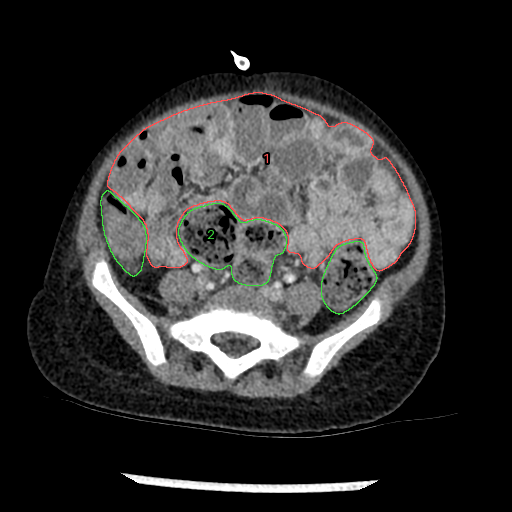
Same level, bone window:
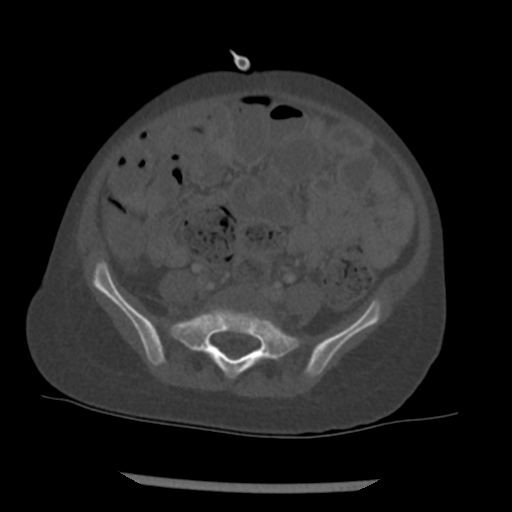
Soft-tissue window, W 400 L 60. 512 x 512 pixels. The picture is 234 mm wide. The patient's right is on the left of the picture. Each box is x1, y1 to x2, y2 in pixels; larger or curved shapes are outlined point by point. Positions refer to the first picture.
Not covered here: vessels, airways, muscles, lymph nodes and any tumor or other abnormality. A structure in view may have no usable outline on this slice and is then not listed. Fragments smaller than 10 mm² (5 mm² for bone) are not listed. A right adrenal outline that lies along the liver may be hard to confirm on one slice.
CT, axial slice, female, 3 years old, contrast-enhanced.
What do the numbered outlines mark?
1: small bowel
2: large bowel
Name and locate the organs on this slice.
[{"structure": "small bowel", "location": ["outline [253, 92, 271, 94, 305, 108, 320, 115, 329, 126, 350, 123, 372, 138, 371, 153, 378, 159, 386, 157, 390, 161, 415, 210, 412, 239, 394, 263, 376, 270, 364, 241, 355, 238, 337, 244, 316, 267, 307, 267, 297, 253, 287, 250, 288, 236, 278, 223, 262, 217, 243, 220, 227, 203, 215, 200, 188, 208, 177, 223, 177, 241, 187, 258, 184, 265, 154, 267, 150, 264, 146, 256, 146, 225, 107, 186, 114, 160, 137, 134, 160, 120, 189, 108]"]},
{"structure": "large bowel", "location": ["outline [106, 190, 110, 191, 127, 206, 138, 217, 145, 228, 146, 243, 143, 262, 141, 270, 134, 276, 126, 272, 116, 261, 104, 235, 100, 200]", "outline [212, 203, 224, 204, 241, 222, 261, 219, 283, 230, 286, 245, 283, 252, 275, 256, 266, 283, 238, 283, 233, 279, 229, 265, 215, 269, 199, 262, 186, 251, 178, 235, 182, 219, 190, 210]", "outline [353, 241, 363, 243, 365, 256, 377, 278, 370, 290, 355, 305, 338, 314, 331, 311, 324, 303, 321, 296, 321, 281, 335, 249, 342, 244]"]},
{"structure": "bone", "location": ["outline [101, 261, 107, 265, 112, 281, 124, 299, 138, 312, 145, 316, 154, 326, 162, 346, 165, 361, 155, 365, 148, 359, 137, 330, 131, 320, 115, 303, 93, 285, 92, 280, 96, 264]", "outline [217, 309, 236, 313, 250, 312, 260, 319, 269, 320, 283, 333, 294, 337, 298, 344, 277, 359, 263, 358, 234, 377, 229, 377, 208, 354, 190, 349, 171, 333, 174, 324] with a hole [227, 330, 249, 334, 257, 338, 261, 345, 239, 358, 230, 358, 209, 340, 213, 333]", "outline [373, 300, 377, 300, 380, 304, 380, 314, 378, 320, 374, 324, 364, 328, 349, 338, 335, 352, 320, 373, 313, 376, 306, 373, 305, 370, 315, 346, 324, 339, 351, 325, 363, 314]"]},
{"structure": "body surface (skin)", "location": ["outline [228, 68, 235, 74, 244, 75, 256, 70, 299, 72, 342, 87, 370, 107, 395, 132, 428, 183, 442, 236, 443, 335, 437, 354, 418, 385, 399, 407, 384, 417, 343, 429, 283, 436, 246, 435, 131, 419, 107, 413, 66, 395, 48, 381, 32, 356, 27, 337, 28, 311, 46, 270, 68, 203, 91, 161, 114, 133, 154, 98, 190, 78]"]}]